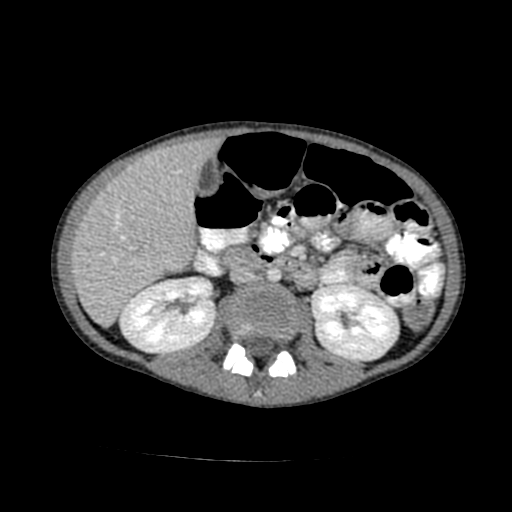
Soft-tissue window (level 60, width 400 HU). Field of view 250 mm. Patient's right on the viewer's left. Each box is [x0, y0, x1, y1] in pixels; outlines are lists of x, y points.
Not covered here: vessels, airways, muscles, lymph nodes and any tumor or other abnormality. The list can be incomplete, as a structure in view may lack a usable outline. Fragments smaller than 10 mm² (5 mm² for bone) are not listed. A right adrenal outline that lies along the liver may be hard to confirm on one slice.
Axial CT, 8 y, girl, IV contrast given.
Outlined structures:
Liver: outline 211,138 220,138 221,141 203,159 193,183 194,239 188,264 181,269 166,271 135,289 108,326 99,324 84,308 72,271 74,246 86,210 124,168 141,156 166,146; about 36.4 cm² on this slice
Right kidney: outline 190,276 202,276 212,284 215,317 208,335 193,346 172,352 151,353 133,346 119,325 119,316 127,301 141,289 156,282; about 14.1 cm² on this slice
Large intestine: outline 250,130 285,131 365,152 405,178 417,196 390,207 368,200 352,209 343,209 329,187 301,179 287,193 269,200 246,242 228,243 218,252 214,259 223,270 221,275 190,271 188,268 197,250 194,199 211,196 219,187 218,146 228,135; outline 415,296 423,296 430,298 438,303 437,309 431,323 421,333 416,333 410,330 405,325 402,319 402,312 404,308; about 36.0 cm² on this slice
Gallbladder: outline 210,155 214,159 216,183 210,192 205,193 201,192 198,189 196,185 196,180 204,162; about 1.3 cm² on this slice
Duodenum: outline 252,242 268,256 276,257 283,255 312,266 316,271 316,284 299,288 289,277 284,275 278,266 270,267 260,275 248,266 227,268 219,262 218,256 226,248 234,245 248,246; about 4.9 cm² on this slice
Small intestine: outline 306,184 326,188 342,212 350,212 365,203 387,209 414,200 424,205 431,214 433,236 440,246 445,267 441,293 436,297 415,293 404,305 394,307 377,292 354,281 319,283 320,270 327,263 328,256 307,243 296,243 278,253 265,251 258,243 259,233 277,205; about 32.0 cm² on this slice
Left kidney: outline 336,283 358,285 379,297 395,312 399,321 398,336 391,347 376,359 361,361 341,357 327,350 318,341 312,294 319,287; about 12.8 cm² on this slice
Skeleton: outline 234,344 237,344 243,348 245,352 245,357 253,366 248,375 233,373 230,368 224,368 224,361 226,356; outline 283,351 287,352 291,357 295,366 295,372 292,374 288,374 286,377 273,376 270,374 269,369 277,359 278,354
Outer skin contour: outline 214,122 306,127 340,134 400,161 434,188 450,210 461,237 465,283 451,325 426,356 398,373 332,399 294,407 267,408 229,403 185,391 105,359 77,336 56,299 50,264 54,233 68,201 95,171 123,152 174,130